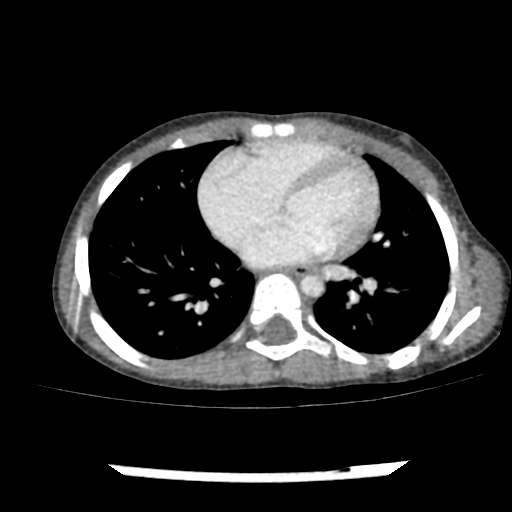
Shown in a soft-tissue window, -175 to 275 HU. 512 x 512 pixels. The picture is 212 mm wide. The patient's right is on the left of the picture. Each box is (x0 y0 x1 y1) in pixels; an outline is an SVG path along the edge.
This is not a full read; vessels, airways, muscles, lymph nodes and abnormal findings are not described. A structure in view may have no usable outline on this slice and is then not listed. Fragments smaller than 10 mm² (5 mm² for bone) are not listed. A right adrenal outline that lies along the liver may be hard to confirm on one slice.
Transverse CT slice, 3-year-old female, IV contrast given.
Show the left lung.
Outline M372 159L394 170L425 201L437 223L447 257V284L435 314L412 339L387 351L375 341L371 348H365L362 343H345L329 333L314 312L316 303L326 294L331 282L347 284L340 314L357 308L364 295L379 304L376 298L378 291L399 295L414 290L413 287H396L391 279L383 284L376 268L362 272L349 261L368 244L380 243L381 250L392 249L388 233L378 228L382 193L380 177L372 166Z with a hole M366 309L376 325L373 334L363 314Z.
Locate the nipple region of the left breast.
At (397 133 412 147).
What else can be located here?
Right lung: outline M220 140L226 145L208 162L197 182V208L210 235L237 258L239 270L243 269L252 276L249 306L238 325L211 347L184 357H156L127 342L105 318L92 289L88 259L90 245L104 203L134 168L162 152Z with a hole M184 292L191 293L195 299H206L208 310L199 316L185 311L183 301L175 302L170 298Z
Heart: outline M266 138H307L327 142L358 155L368 164L377 186L378 211L367 237L348 255L336 260L299 262L260 270L244 263L210 229L198 199V187L205 170L223 150L242 142Z
Spinal canal: (262 314 294 345)
Esophagus: (291 265 315 276)
Skeleton: (75 237 89 294); outline M92 312L101 317L121 339L140 354L141 357L139 360L146 366H140L131 363L120 357L110 348L95 330L90 317Z; (98 163 130 203); (165 140 183 149); outline M273 274L284 275L295 286L300 301L298 308L301 311L302 327L330 347L327 355L304 348L281 359H273L246 345L250 341L257 340L265 346H280L292 342L297 337V331L291 322L279 312L274 313L260 324H254L250 320L254 309L256 288L264 278Z; (252 124 293 137); outline M309 316L313 318L316 324L324 332L348 348L363 356L367 361L366 363L357 364L339 357L336 352L335 345L310 324L308 321Z; (385 345 419 369); outline M427 195L431 196L440 205L447 215L454 230L458 248L456 277H454V274L452 272L448 251L446 248L442 231L428 201Z; outline M452 280L455 281L456 288L455 301L452 312L440 333L434 339H431L429 333L430 328L444 299L452 289Z; outline M477 306L480 308V313L476 320L464 329L451 343L445 344L442 340L450 333L455 325L470 310Z
Outer skin contour: outline M215 111L343 113L389 126L420 143L446 172L474 225L510 263V305L492 341L470 359L418 379L320 390L204 391L169 388L124 375L83 351L62 327L52 291L58 249L76 203L102 165L133 140L171 120Z